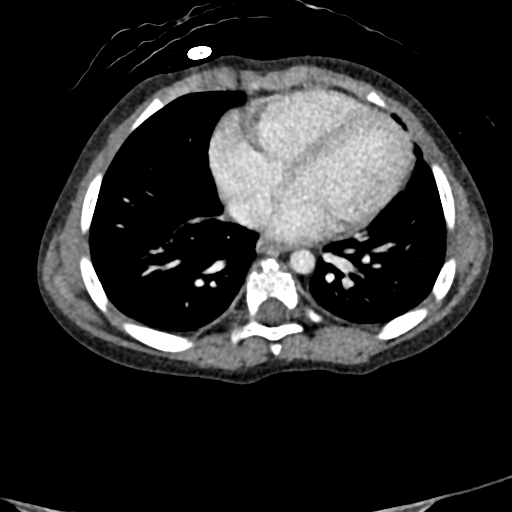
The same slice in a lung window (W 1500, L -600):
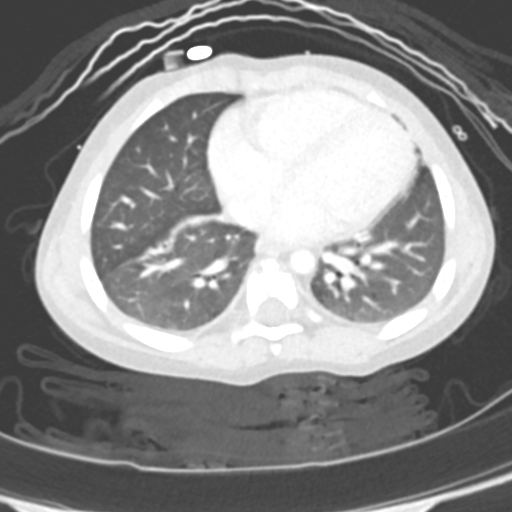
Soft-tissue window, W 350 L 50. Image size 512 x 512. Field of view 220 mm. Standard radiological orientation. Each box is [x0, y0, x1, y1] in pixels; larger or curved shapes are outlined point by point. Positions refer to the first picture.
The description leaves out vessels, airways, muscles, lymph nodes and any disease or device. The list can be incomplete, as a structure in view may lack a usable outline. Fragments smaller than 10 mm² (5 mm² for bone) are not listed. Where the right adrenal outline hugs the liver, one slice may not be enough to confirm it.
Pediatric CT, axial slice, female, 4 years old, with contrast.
On this slice:
Right lung: outline 212,91 236,92 243,96 215,123 209,137 207,163 221,207 218,218 253,232 256,235 255,254 239,289 219,315 194,329 165,329 127,315 109,298 92,260 90,228 106,172 128,137 149,117 177,98 with a hole 176,258 181,261 173,268 163,271 150,269 153,265 with a hole 221,258 226,260 222,270 214,274 204,272. Heart: outline 314,87 347,94 396,122 411,141 412,165 403,186 361,228 340,239 307,247 281,242 230,218 212,172 209,150 214,130 228,111 240,110 248,101 257,98. Esophagus: [256, 237, 278, 252]. The spinal canal is at outline 269,298 279,300 285,305 288,311 287,317 276,324 268,324 263,321 259,316 262,304. Left lung: outline 420,164 431,173 443,217 443,258 429,290 410,307 374,321 357,317 349,319 325,307 310,287 320,263 327,266 323,270 323,280 333,295 336,298 340,295 333,285 338,281 343,298 349,302 348,293 356,287 354,277 365,283 368,277 363,270 365,267 376,271 384,267 373,256 390,254 392,249 399,248 405,254 424,260 410,250 412,246 421,246 420,241 401,245 395,239 387,239 374,245 367,244 372,239 373,228 382,217 408,194. Bones: outline 84,258 90,263 105,295 106,301 104,305 104,310 99,307 93,300 84,283 80,267 80,263; outline 97,176 100,176 100,183 95,205 93,208 89,224 83,230 81,225 81,215 84,198 90,184; outline 127,324 148,328 176,336 184,339 190,345 185,349 179,351 166,351 158,349 144,343 129,333 125,328; outline 156,99 159,100 162,105 134,127 133,126 138,118; outline 252,322 255,322 259,325 268,328 296,324 301,328 301,330 287,333 277,339 269,339 257,334 248,335 245,337 238,337 235,340 232,338 233,336 241,333; outline 268,259 275,261 278,265 277,270 279,272 290,275 295,289 296,302 295,305 290,308 280,299 272,296 264,299 257,306 256,310 251,313 247,301 247,285 253,272 259,275 264,272 261,264; [368, 92, 383, 105]; outline 418,310 424,310 425,315 414,326 394,337 385,339 379,336 384,330 384,328 391,321 407,313; outline 435,166 445,176 451,191 454,205 454,219 453,224 451,226 449,225 444,213 433,169; [434, 260, 455, 298]. Skin surface at outline 221,56 259,59 327,56 355,62 402,86 437,121 479,191 493,240 489,269 477,300 461,322 442,339 414,355 365,373 293,371 249,383 228,383 121,365 79,343 54,318 38,285 38,252 54,205 88,139 118,101 145,78 203,64.